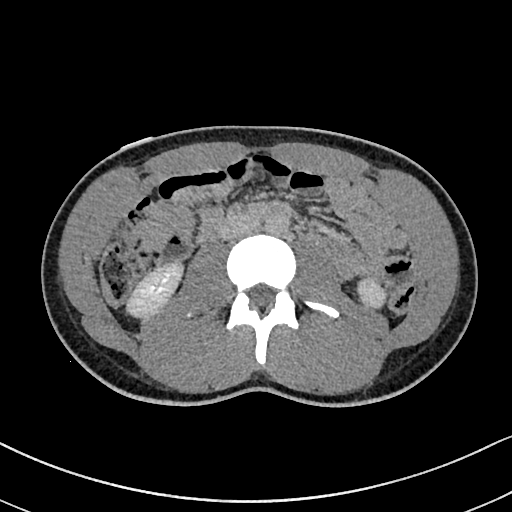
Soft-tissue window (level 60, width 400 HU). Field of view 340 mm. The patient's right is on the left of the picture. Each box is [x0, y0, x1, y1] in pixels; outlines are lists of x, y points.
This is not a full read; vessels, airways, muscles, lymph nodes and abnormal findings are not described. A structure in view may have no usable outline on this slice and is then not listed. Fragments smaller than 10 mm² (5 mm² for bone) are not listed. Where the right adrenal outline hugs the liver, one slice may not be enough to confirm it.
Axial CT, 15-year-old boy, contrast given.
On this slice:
[{"structure": "small intestine", "location": ["outline 253,153 269,154 292,168 356,181 412,239 417,278 388,289 365,274 357,274 341,282 319,249 299,242 301,233 310,232 352,246 355,243 347,226 332,209 329,198 323,194 297,195 271,185 264,177 245,183 223,198 225,207 219,238 212,243 202,242 184,261 169,260 156,265 157,253 151,247 111,239 120,221 141,198 149,196 154,201 158,200 154,188 163,179 178,172 218,168"]},
{"structure": "large intestine", "location": ["[99, 241, 153, 307]", "[387, 282, 415, 314]"]},
{"structure": "right kidney", "location": ["[128, 262, 183, 318]"]},
{"structure": "left kidney", "location": ["[357, 278, 386, 308]"]},
{"structure": "skeleton", "location": ["outline 261,234 281,240 293,253 295,272 284,289 294,304 294,316 298,324 296,328 287,324 276,324 272,327 262,364 255,356 254,328 249,324 236,324 231,329 227,327 232,305 239,292 226,267 230,252 236,244 250,236 with a hole 258,282 281,290 276,295 274,307 261,320 255,310 249,309 249,300 242,291", "outline 307,301 316,302 332,307 339,314 337,317 330,316 321,310 310,307 306,303"]},
{"structure": "outer skin contour", "location": ["outline 205,126 298,126 362,138 406,156 442,186 459,210 473,243 477,292 463,335 436,368 414,386 393,397 348,407 311,405 265,391 252,391 203,405 164,405 114,391 72,356 52,326 40,277 46,236 60,206 91,168 123,146 152,136"]}]